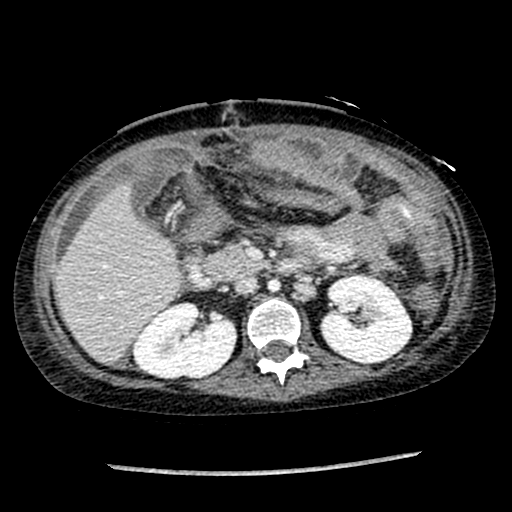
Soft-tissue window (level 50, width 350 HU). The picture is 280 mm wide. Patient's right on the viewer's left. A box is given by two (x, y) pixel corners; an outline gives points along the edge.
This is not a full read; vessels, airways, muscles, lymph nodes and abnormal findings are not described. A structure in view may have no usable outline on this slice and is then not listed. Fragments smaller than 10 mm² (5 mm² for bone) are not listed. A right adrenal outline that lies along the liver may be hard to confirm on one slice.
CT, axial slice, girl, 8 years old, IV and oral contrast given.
Anatomy:
- Spinal canal: outline (270, 340) (284, 340) (287, 343) (289, 352) (284, 359) (273, 360) (266, 355) (264, 348) (266, 343)
- Liver: outline (126, 182) (130, 183) (129, 201) (134, 214) (173, 246) (181, 289) (171, 302) (138, 330) (124, 356) (106, 365) (92, 357) (68, 329) (58, 305) (54, 275) (94, 206) (110, 190); about 42.6 cm² on this slice
- Stomach: outline (215, 203) (221, 204) (227, 210) (230, 217) (227, 226) (220, 233) (206, 241) (195, 244) (188, 242) (184, 238) (182, 232) (183, 225) (186, 220) (199, 208); about 4.1 cm² on this slice
- Pancreas: outline (232, 244) (240, 244) (243, 247) (245, 256) (251, 261) (267, 261) (267, 268) (257, 274) (234, 281) (220, 282) (212, 278) (204, 269) (204, 257); about 4.9 cm² on this slice
- Duodenum: outline (195, 245) (201, 249) (202, 269) (215, 285) (214, 287) (207, 290) (193, 291) (188, 286) (182, 272) (182, 255) (186, 249); outline (291, 256) (306, 257) (310, 263) (309, 272) (292, 273) (286, 275) (278, 273) (274, 266) (275, 263) (279, 259); about 4.7 cm² on this slice
- Right kidney: outline (181, 303) (194, 304) (199, 316) (205, 321) (215, 317) (230, 320) (236, 331) (233, 350) (217, 370) (204, 376) (163, 378) (147, 373) (134, 359) (136, 340) (156, 316); about 17.4 cm² on this slice
- Left kidney: outline (351, 276) (366, 276) (384, 284) (400, 301) (411, 322) (411, 334) (405, 345) (384, 360) (360, 363) (349, 359) (330, 347) (322, 335) (320, 320) (333, 307) (328, 290) (334, 283); about 18.1 cm² on this slice
- Skeleton: outline (271, 299) (282, 301) (295, 310) (299, 321) (299, 334) (295, 343) (291, 343) (281, 338) (275, 338) (259, 348) (253, 343) (248, 334) (248, 321) (255, 308); outline (295, 351) (307, 357) (302, 361) (300, 367) (292, 366) (286, 370) (283, 382) (280, 382) (275, 372) (267, 371) (263, 373) (258, 365) (258, 363) (262, 359) (269, 359) (278, 363) (282, 362)
- Outer skin contour: outline (256, 98) (298, 100) (340, 108) (396, 133) (445, 167) (475, 208) (491, 251) (495, 307) (483, 341) (457, 369) (427, 387) (398, 397) (347, 407) (271, 415) (183, 417) (99, 407) (64, 395) (45, 379) (28, 356) (14, 317) (16, 263) (39, 207) (78, 160) (127, 124) (187, 104)